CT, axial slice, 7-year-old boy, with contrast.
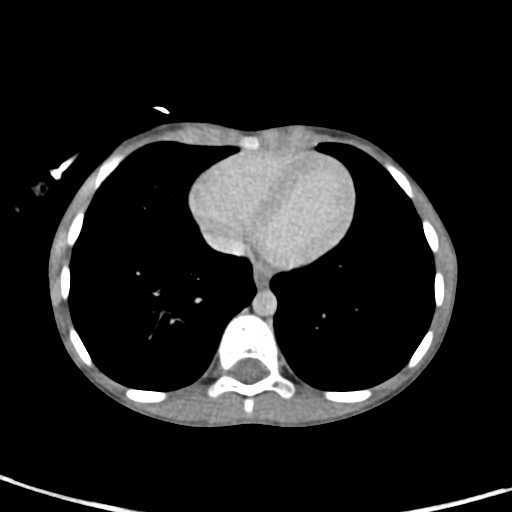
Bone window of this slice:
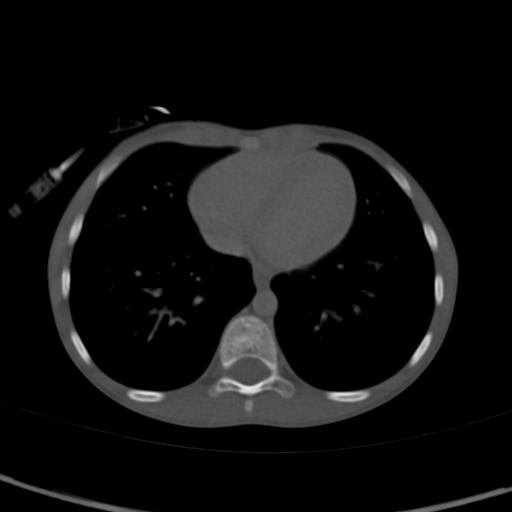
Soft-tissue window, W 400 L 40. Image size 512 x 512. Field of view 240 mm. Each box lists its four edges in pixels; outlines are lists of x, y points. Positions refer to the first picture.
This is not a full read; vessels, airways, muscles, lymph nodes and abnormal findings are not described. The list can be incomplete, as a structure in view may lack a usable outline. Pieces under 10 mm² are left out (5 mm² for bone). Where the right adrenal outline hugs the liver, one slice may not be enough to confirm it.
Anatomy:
Vertebral canal: outline (244, 359) (253, 359) (260, 364) (262, 372) (260, 377) (256, 381) (245, 382) (237, 376) (237, 365) (240, 361)
Right lung: outline (159, 142) (231, 149) (230, 153) (196, 173) (187, 189) (187, 209) (209, 248) (220, 254) (244, 258) (249, 263) (255, 287) (251, 300) (225, 324) (203, 372) (190, 383) (165, 391) (131, 387) (107, 375) (88, 352) (70, 312) (72, 253) (98, 189) (129, 156) with a hole (145, 287) (160, 287) (162, 294) (155, 298) (143, 290) with a hole (162, 307) (167, 307) (186, 323) (176, 322) (169, 326) (169, 317) (165, 314) (148, 341) (157, 319) (157, 315) (149, 311)
Left lung: outline (323, 144) (350, 146) (374, 160) (393, 179) (409, 199) (433, 259) (433, 312) (427, 329) (405, 364) (374, 385) (344, 391) (315, 387) (290, 366) (276, 336) (274, 317) (278, 311) (278, 298) (270, 286) (278, 274) (306, 270) (321, 260) (340, 245) (352, 227) (357, 201) (354, 178) (339, 157) (319, 148)
Heart: outline (278, 149) (315, 152) (335, 159) (348, 172) (354, 194) (351, 218) (342, 236) (315, 259) (285, 269) (271, 267) (217, 244) (196, 220) (189, 201) (195, 181) (219, 162) (242, 152)
Esophagus: left=255, top=268, right=270, bottom=286
Bone: left=60, top=267, right=69, bottom=297; left=67, top=213, right=82, bottom=243; left=70, top=330, right=90, bottom=364; left=95, top=158, right=119, bottom=186; left=127, top=390, right=164, bottom=402; outline (240, 316) (254, 316) (269, 328) (276, 349) (277, 372) (293, 387) (293, 392) (288, 397) (282, 396) (274, 389) (264, 389) (252, 395) (233, 390) (223, 391) (215, 396) (210, 395) (210, 390) (224, 376) (251, 385) (263, 380) (271, 373) (261, 360) (250, 356) (241, 357) (226, 369) (222, 366) (220, 347) (224, 334) (230, 323); left=245, top=400, right=253, bottom=411; left=326, top=391, right=369, bottom=402; left=388, top=166, right=411, bottom=195; left=410, top=332, right=432, bottom=366; left=424, top=222, right=438, bottom=250; left=435, top=274, right=444, bottom=305
Body surface (skin): outline (173, 122) (207, 122) (240, 129) (291, 124) (320, 126) (368, 144) (413, 181) (449, 236) (455, 255) (456, 284) (441, 340) (429, 361) (409, 383) (381, 403) (332, 422) (296, 427) (261, 424) (203, 427) (172, 423) (136, 411) (115, 399) (86, 374) (66, 347) (52, 302) (49, 261) (56, 231) (77, 192) (119, 146) (154, 127)